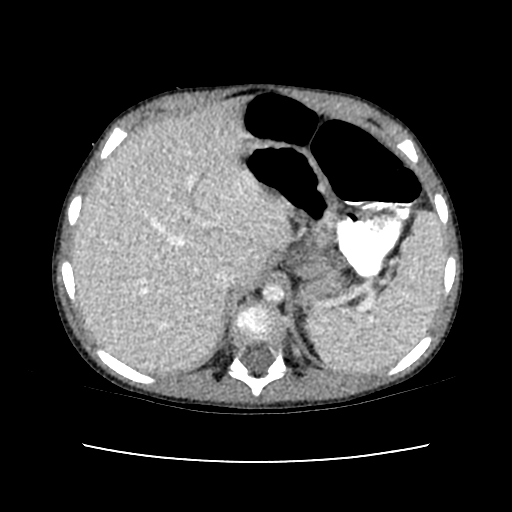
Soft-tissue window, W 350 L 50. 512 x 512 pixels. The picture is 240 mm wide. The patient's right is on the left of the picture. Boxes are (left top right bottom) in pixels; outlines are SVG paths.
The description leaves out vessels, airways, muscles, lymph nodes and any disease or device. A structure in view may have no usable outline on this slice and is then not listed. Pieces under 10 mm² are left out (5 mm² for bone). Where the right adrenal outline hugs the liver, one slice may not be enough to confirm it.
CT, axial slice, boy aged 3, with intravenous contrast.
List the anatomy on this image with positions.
- Spinal canal: outline M255 342H261L269 345L274 353L273 361L263 372H253L249 370L241 359L242 349L246 345Z
- Liver: outline M247 95L239 109L243 140L236 163L254 184L282 204L291 232L261 271L230 284L225 295L221 335L204 358L176 374L144 373L108 353L93 337L82 316L74 279V252L86 197L105 164L135 131L208 104Z
- Spleen: outline M420 210L436 214L444 253L441 294L424 335L400 359L382 371L354 372L326 366L315 352L304 327L306 314L320 306H348L362 313L369 311L396 274L400 246L411 233Z
- Stomach: outline M264 143L297 146L307 153L317 168L335 211V225L328 249L330 262L293 265L285 261L299 240L301 229L292 220L286 205L273 192L254 181L240 164V155L246 146Z
- Pancreas: outline M313 263L327 264L337 270L345 282L346 290L342 294L334 297H312L299 283L295 271L301 266Z
- Large intestine: outline M266 90L282 92L331 114L370 122L391 139L416 169L424 195L376 277L366 279L357 275L338 249L336 203L309 152L294 143L246 139L242 108L253 94Z
- Skeleton: (61 262 74 298); (68 196 81 224); outline M100 350L104 351L137 372L151 378L152 381L148 383L138 382L119 374L103 362L98 354Z; (101 128 126 158); outline M279 355L281 356L283 364L285 366L282 375L277 379H274L264 385L257 395L252 392V389L244 381L235 378L230 374V372L232 371L230 367L234 360L237 358L247 370V374L250 377L256 379L263 378L268 374L269 367Z; (238 308 264 332); outline M426 337L430 339V342L424 352L407 367L391 374L390 371L421 340Z; (398 139 417 162); (434 194 447 222); (444 257 455 291)
- Outer skin contour: outline M236 84L273 90L321 89L365 99L400 120L431 160L455 211L462 246V283L457 310L447 336L432 359L409 379L350 401L311 407L234 409L183 404L141 395L111 383L86 362L70 340L54 297L52 254L62 205L91 148L118 115L151 96L177 88Z